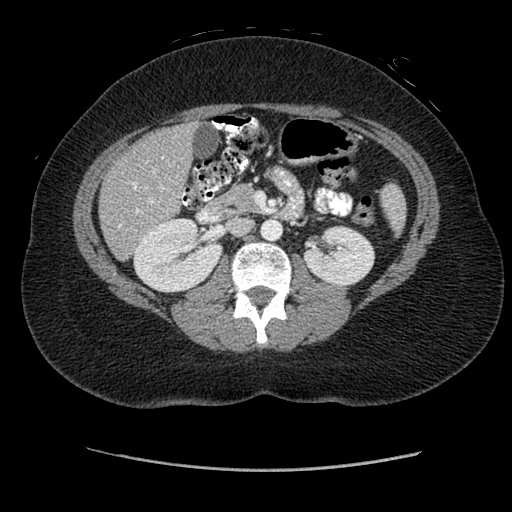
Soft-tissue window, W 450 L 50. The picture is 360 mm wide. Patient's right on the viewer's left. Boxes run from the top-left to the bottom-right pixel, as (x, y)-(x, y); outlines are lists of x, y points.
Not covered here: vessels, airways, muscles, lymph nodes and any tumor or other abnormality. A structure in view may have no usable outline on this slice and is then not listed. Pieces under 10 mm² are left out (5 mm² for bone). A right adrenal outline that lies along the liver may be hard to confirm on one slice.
Axial CT, 13 y, male, with intravenous and oral contrast.
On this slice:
| Organ or tissue | Where |
|---|---|
| Liver | outline (192, 121) (197, 122) (189, 139) (192, 161) (180, 195) (179, 211) (149, 228) (126, 260) (118, 259) (104, 238) (99, 220) (99, 193) (105, 176) (126, 152) (140, 142) (165, 128) |
| Right kidney | outline (173, 219) (190, 219) (197, 229) (194, 238) (178, 249) (179, 260) (182, 261) (210, 244) (219, 244) (222, 250) (214, 267) (199, 283) (183, 290) (161, 291) (149, 286) (138, 276) (134, 267) (134, 252) (141, 239) (151, 229) |
| Large intestine | outline (219, 114) (255, 117) (266, 130) (268, 142) (263, 147) (255, 147) (247, 156) (249, 164) (244, 171) (233, 175) (211, 199) (204, 201) (198, 209) (192, 211) (183, 205) (181, 197) (186, 185) (192, 180) (193, 167) (207, 158) (212, 157) (218, 160) (226, 147) (225, 133) (212, 122) (212, 117); outline (345, 155) (351, 158) (351, 169) (349, 173) (341, 180) (339, 185) (333, 188) (322, 181) (315, 168) (315, 164) (322, 160); outline (363, 194) (371, 195) (374, 201) (373, 211) (375, 215) (375, 221) (368, 226) (357, 224) (351, 219) (351, 216) (355, 212) (356, 204) (361, 195) |
| Gallbladder | outline (201, 122) (209, 122) (215, 127) (218, 132) (217, 146) (214, 152) (207, 157) (197, 156) (191, 147) (191, 136) (193, 130) |
| Duodenum | outline (214, 199) (217, 199) (224, 207) (236, 210) (238, 213) (222, 221) (214, 223) (199, 223) (195, 218) (195, 214) |
| Pancreas | outline (242, 183) (248, 184) (252, 187) (254, 192) (253, 199) (260, 208) (260, 213) (252, 211) (241, 213) (233, 204) (224, 205) (219, 199) (218, 196) (233, 186) |
| Spinal canal | outline (255, 287) (267, 288) (271, 292) (271, 296) (269, 299) (264, 302) (256, 302) (252, 300) (250, 297) (250, 291) |
| Small intestine | outline (273, 165) (283, 166) (288, 169) (295, 175) (301, 184) (304, 192) (305, 211) (299, 219) (285, 220) (279, 218) (276, 215) (276, 213) (285, 205) (288, 198) (264, 175) (266, 169); outline (317, 187) (327, 188) (335, 192) (345, 191) (349, 193) (352, 197) (352, 209) (350, 213) (345, 217) (341, 217) (331, 213) (322, 214) (315, 210) (313, 201) (314, 191); (349, 168)-(357, 182) |
| Stomach | outline (298, 117) (323, 118) (343, 126) (354, 136) (357, 143) (356, 149) (349, 153) (327, 157) (305, 165) (288, 163) (279, 153) (278, 138) (284, 124) (288, 120) |
| Left kidney | outline (334, 226) (344, 226) (355, 230) (369, 242) (373, 250) (373, 262) (370, 269) (363, 277) (350, 284) (335, 284) (322, 279) (308, 267) (304, 260) (304, 253) (311, 248) (318, 248) (326, 256) (331, 256) (337, 251) (346, 249) (343, 245) (331, 244) (324, 238) (325, 230) |
| Spleen | outline (387, 182) (395, 183) (400, 188) (405, 200) (405, 221) (399, 237) (395, 236) (380, 205) (380, 190) (382, 186) |
| Skeleton | outline (253, 243) (270, 244) (279, 248) (285, 254) (290, 267) (289, 289) (283, 300) (285, 318) (269, 319) (264, 327) (267, 339) (263, 343) (259, 343) (256, 339) (256, 328) (248, 317) (234, 317) (238, 290) (232, 275) (232, 265) (237, 253) (244, 246) with a hole (254, 285) (264, 285) (277, 292) (263, 310) (261, 317) (242, 293) (243, 290) |
| Outer skin contour | outline (248, 35) (312, 40) (381, 68) (434, 112) (465, 156) (481, 208) (501, 252) (503, 299) (497, 324) (483, 349) (468, 365) (436, 387) (408, 399) (369, 406) (304, 403) (259, 395) (226, 405) (138, 409) (111, 403) (80, 389) (55, 370) (38, 349) (22, 306) (22, 266) (30, 236) (36, 188) (61, 139) (111, 84) (147, 61) (194, 42) |